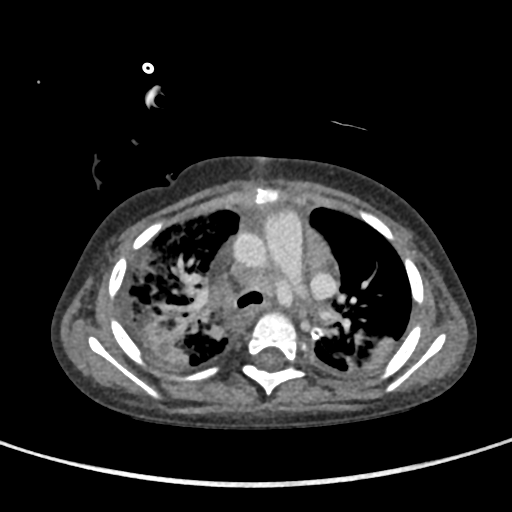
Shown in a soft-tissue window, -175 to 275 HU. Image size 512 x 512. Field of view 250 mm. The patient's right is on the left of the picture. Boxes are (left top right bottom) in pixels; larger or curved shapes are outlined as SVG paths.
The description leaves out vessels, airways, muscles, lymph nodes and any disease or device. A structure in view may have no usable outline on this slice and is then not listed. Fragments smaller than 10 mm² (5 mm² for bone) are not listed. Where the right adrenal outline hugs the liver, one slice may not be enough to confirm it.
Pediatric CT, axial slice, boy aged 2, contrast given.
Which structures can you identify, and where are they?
Right lung: (130 274 176 302); outline M218 210H229L236 214L238 226L237 230L219 248L205 271L191 270L190 263L181 257L174 261H163L153 248L154 240L167 228Z; (188 334 226 364); area 11.7 cm²
Esophagus: (231 312 253 330)
Thymus: outline M268 204H273L274 210L266 218L264 222L263 236L261 237L255 231L246 229L242 226L243 218L247 213L255 208Z; area 1.5 cm²
Vertebral canal: (258 348 283 371)
Left lung: outline M317 208L338 211L365 223L378 232L398 255L407 276L411 299L409 318L399 337L367 335L352 328L349 314L358 299L340 290L338 262L326 239L310 223V215Z; (316 338 354 362); area 19.0 cm²
Bone: outline M90 337L95 338L101 346L122 367L144 383L156 394L152 395L149 393L110 361L95 352L89 345L88 340Z; (109 258 125 296); outline M112 321L117 322L121 326L138 349L139 357L141 360L140 363L132 359L117 342L111 327Z; (133 224 161 248); (186 368 216 380); outline M248 365L268 373L278 372L291 368L296 371L302 372L303 375L282 381L275 385L269 393H267L265 388L260 383L244 372L243 368Z; (249 314 295 360); (257 190 277 202); outline M362 213L373 216L379 220L387 227L392 236L389 238L380 232L362 217Z; outline M415 327H419L420 331L417 343L413 351L398 369L384 377L386 368L391 359Z; outline M442 334L445 336V338L441 347L397 386L393 389L388 390V387L391 384L400 378L419 361L433 342Z; outline M407 259L414 265L421 278L423 298L420 302L416 300L412 294V289L405 265Z
Body surface (skin): outline M222 156H273L325 162L362 174L400 196L432 230L471 306L475 320V347L462 375L438 397L400 413L351 423L291 429H206L152 423L111 411L83 393L64 372L56 357L52 346V319L64 287L88 241L102 221L131 196L167 184L193 164Z